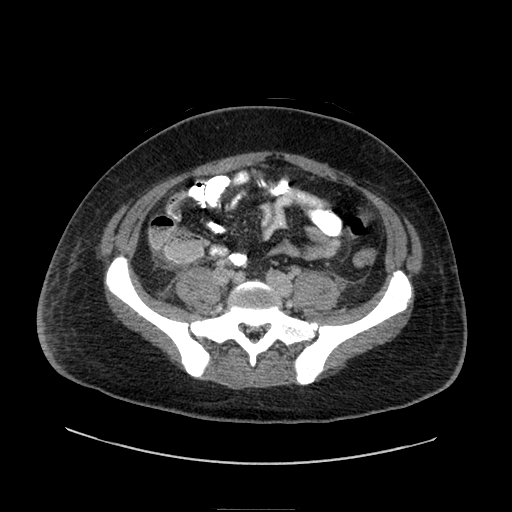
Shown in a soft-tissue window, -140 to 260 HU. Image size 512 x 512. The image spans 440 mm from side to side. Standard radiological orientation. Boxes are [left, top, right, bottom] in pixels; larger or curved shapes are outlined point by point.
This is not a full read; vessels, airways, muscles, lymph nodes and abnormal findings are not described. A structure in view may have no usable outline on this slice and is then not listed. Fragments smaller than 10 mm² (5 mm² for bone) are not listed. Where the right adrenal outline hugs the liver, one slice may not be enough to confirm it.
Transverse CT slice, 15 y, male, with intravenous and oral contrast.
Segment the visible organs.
[{"structure": "large intestine", "location": ["[147, 213, 208, 264]", "[344, 212, 368, 238]", "[352, 246, 376, 268]"]},
{"structure": "small intestine", "location": ["outline 252,167 263,167 274,175 290,179 329,203 342,221 339,246 332,257 308,261 301,254 298,257 284,253 266,255 281,240 298,246 304,244 308,240 304,225 313,222 306,212 285,206 283,210 288,228 274,230 263,241 261,224 266,187 262,184 248,187 228,210 189,202 183,208 180,222 166,213 167,200 184,186 203,178", "[205, 222, 225, 234]", "outline 213,243 224,246 233,253 244,252 247,255 247,261 245,265 242,267 236,267 223,259 210,258 208,256 208,250"]},
{"structure": "skeleton", "location": ["outline 119,257 126,260 133,288 150,309 188,325 219,317 233,306 254,309 276,306 287,316 315,323 319,328 353,323 365,317 379,303 397,271 407,278 411,295 403,310 339,343 327,356 321,371 311,382 303,384 297,380 295,363 300,354 318,339 317,329 312,337 290,344 275,339 256,355 252,365 249,354 234,339 217,342 196,335 188,325 190,337 209,356 202,373 194,376 186,370 173,340 110,290 106,283 107,272 with a hole 240,322 253,326 268,322 271,327 262,338 252,343 238,329", "[236, 281, 269, 290]"]},
{"structure": "outer skin contour", "location": ["outline 255,104 290,106 357,124 393,149 428,189 449,234 467,321 463,363 452,383 442,391 400,409 328,423 211,421 137,405 80,385 58,373 44,355 36,328 36,311 44,278 69,220 94,184 147,137 186,116 223,106"]}]